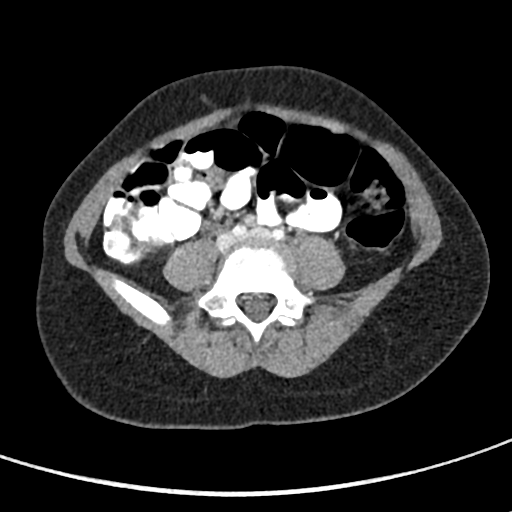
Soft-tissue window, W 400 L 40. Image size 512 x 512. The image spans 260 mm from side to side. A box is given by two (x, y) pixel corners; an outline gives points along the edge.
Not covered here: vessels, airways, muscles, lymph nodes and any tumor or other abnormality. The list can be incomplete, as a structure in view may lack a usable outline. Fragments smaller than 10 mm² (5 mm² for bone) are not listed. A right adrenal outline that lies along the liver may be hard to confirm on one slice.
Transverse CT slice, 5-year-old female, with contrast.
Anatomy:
- Large intestine: outline (147, 188) (155, 188) (162, 194) (158, 206) (148, 210) (144, 218) (164, 245) (154, 249) (140, 260) (126, 264) (111, 258) (104, 251) (102, 213) (114, 190) (121, 189) (132, 194); outline (293, 121) (352, 134) (376, 148) (393, 166) (405, 187) (407, 219) (402, 235) (385, 251) (363, 247) (344, 236) (344, 224) (358, 203) (357, 197) (346, 188) (327, 188) (307, 182) (280, 157) (286, 130)
- Small intestine: outline (252, 109) (285, 118) (286, 126) (276, 155) (304, 183) (336, 194) (342, 210) (338, 224) (325, 232) (308, 231) (288, 224) (268, 227) (257, 220) (252, 205) (233, 210) (211, 203) (192, 235) (176, 242) (163, 239) (146, 218) (149, 211) (155, 211) (163, 202) (162, 190) (146, 186) (128, 191) (118, 184) (121, 178) (144, 153) (194, 130) (230, 121) (239, 113)
- Bones: outline (117, 282) (122, 282) (130, 286) (156, 302) (165, 311) (167, 319) (163, 323) (158, 323) (139, 311) (117, 290); outline (241, 248) (263, 250) (274, 255) (282, 263) (295, 288) (307, 300) (301, 314) (291, 324) (271, 321) (257, 338) (243, 323) (226, 323) (200, 304) (201, 298) (216, 283) (228, 257) with a hole (246, 291) (265, 291) (276, 297) (275, 308) (263, 322) (252, 322) (237, 306) (236, 297)
- Skin surface: outline (266, 65) (303, 66) (348, 82) (382, 107) (434, 161) (467, 202) (485, 239) (490, 276) (483, 309) (471, 330) (432, 374) (395, 401) (367, 413) (320, 423) (227, 430) (150, 429) (104, 418) (80, 404) (64, 388) (51, 369) (38, 338) (34, 295) (48, 208) (78, 163) (137, 103) (156, 89) (200, 72)